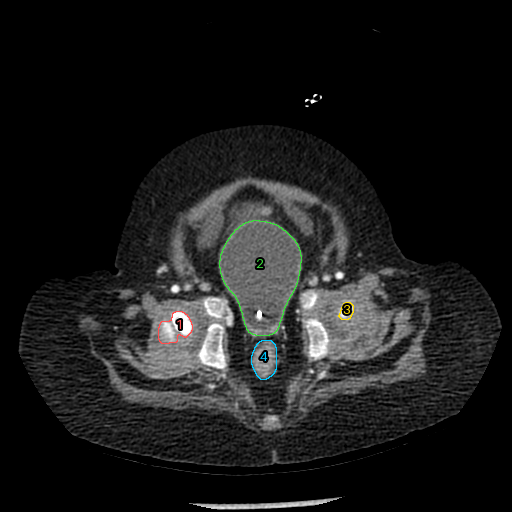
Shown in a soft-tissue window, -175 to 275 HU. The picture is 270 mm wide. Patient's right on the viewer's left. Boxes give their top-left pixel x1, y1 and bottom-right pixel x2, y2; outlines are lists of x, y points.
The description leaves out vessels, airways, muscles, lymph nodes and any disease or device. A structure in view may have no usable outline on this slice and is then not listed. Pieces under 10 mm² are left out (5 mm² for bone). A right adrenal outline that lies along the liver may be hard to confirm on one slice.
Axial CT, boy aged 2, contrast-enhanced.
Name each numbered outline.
1: right femoral head
2: urinary bladder
3: left femoral head
4: rectum
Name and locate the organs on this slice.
- Right femoral head: outline [175, 311, 182, 311, 187, 314, 192, 324, 192, 330, 186, 337, 179, 334, 177, 336, 176, 342, 161, 343, 158, 339, 159, 324, 161, 321, 170, 320, 172, 313]
- Urinary bladder: outline [252, 220, 281, 227, 295, 240, 301, 255, 296, 286, 277, 330, 269, 335, 248, 332, 239, 304, 225, 285, 219, 267, 220, 254, 230, 235, 240, 225]
- Rectum: outline [261, 340, 271, 340, 276, 347, 276, 369, 274, 373, 266, 379, 260, 379, 256, 375, 251, 364, 251, 355, 254, 347]
- Small intestine: x1=259 y1=203 x2=272 y2=216
- Left femoral head: x1=338 y1=302 x2=353 y2=319
- Other bones: outline [213, 324, 218, 324, 222, 328, 221, 352, 224, 357, 223, 360, 225, 364, 223, 367, 216, 367, 204, 363, 199, 356, 200, 351, 208, 335, 208, 329]; x1=204 y1=298 x2=222 y2=317; x1=304 y1=292 x2=316 y2=308; outline [310, 320, 316, 320, 321, 324, 328, 340, 326, 343, 325, 353, 317, 357, 314, 357, 310, 354, 311, 342, 306, 327, 307, 322]
- Outer skin contour: outline [259, 123, 304, 130, 339, 149, 372, 184, 387, 212, 395, 239, 408, 256, 423, 262, 459, 264, 480, 281, 496, 308, 499, 329, 477, 383, 460, 408, 435, 425, 381, 445, 306, 463, 251, 468, 192, 465, 133, 455, 82, 439, 51, 409, 22, 358, 20, 328, 30, 298, 50, 280, 98, 270, 110, 264, 140, 182, 171, 149, 209, 131]